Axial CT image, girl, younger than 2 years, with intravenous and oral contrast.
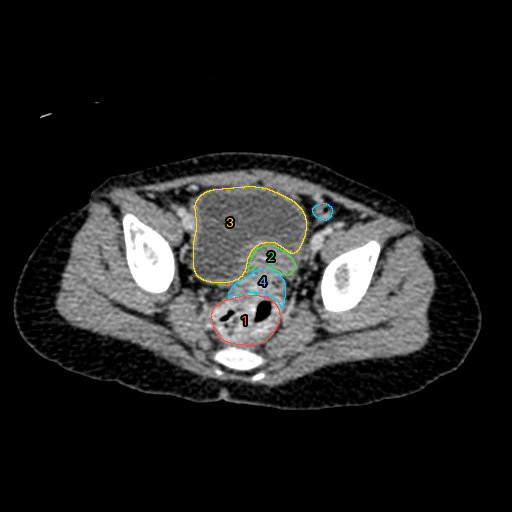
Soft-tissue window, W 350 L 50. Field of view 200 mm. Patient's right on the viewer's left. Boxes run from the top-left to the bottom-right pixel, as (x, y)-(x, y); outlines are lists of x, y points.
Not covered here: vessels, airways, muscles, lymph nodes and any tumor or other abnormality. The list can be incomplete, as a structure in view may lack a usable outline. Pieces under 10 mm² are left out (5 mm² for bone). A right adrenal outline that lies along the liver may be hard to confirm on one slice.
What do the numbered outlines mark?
1: rectum
2: uterus and cervix
3: urinary bladder
4: large intestine
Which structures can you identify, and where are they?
Urinary bladder: outline (244, 186) (267, 188) (294, 201) (306, 219) (303, 241) (294, 253) (274, 242) (260, 243) (251, 251) (245, 271) (238, 279) (229, 282) (203, 280) (193, 268) (195, 202) (209, 190)
Rectum: outline (247, 295) (259, 295) (271, 299) (279, 309) (279, 322) (270, 337) (260, 343) (235, 344) (224, 341) (214, 330) (211, 319) (212, 309) (224, 300)
Large intestine: outline (262, 268) (274, 271) (284, 280) (285, 297) (282, 307) (274, 298) (264, 293) (248, 292) (228, 296) (228, 292) (236, 282) (255, 270); (312, 203)-(332, 220)
Uterus and cervix: (248, 245)-(295, 275)
Skeleton: outline (127, 214) (131, 214) (156, 232) (167, 243) (171, 251) (174, 264) (173, 277) (167, 288) (161, 292) (144, 289) (132, 275) (127, 260) (123, 226) (124, 217); (216, 348)-(261, 369); outline (371, 241) (379, 245) (379, 252) (365, 292) (354, 306) (346, 310) (336, 312) (327, 309) (321, 294) (321, 283) (326, 268) (342, 254)
Outer skin contour: outline (225, 151) (277, 153) (313, 160) (383, 192) (404, 206) (454, 258) (477, 298) (480, 327) (464, 360) (433, 383) (401, 397) (357, 406) (287, 410) (224, 402) (193, 402) (146, 393) (79, 375) (36, 352) (17, 327) (14, 296) (22, 269) (46, 231) (114, 176)